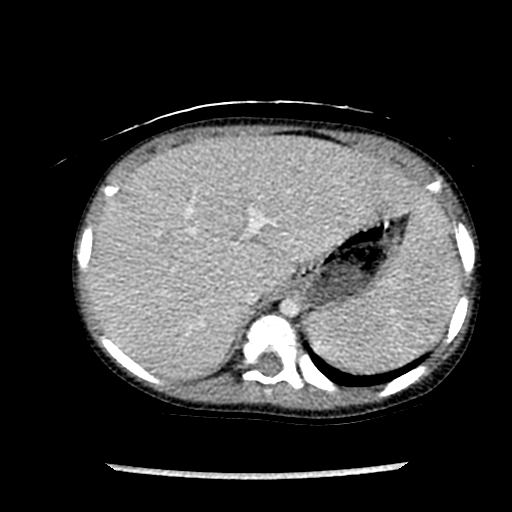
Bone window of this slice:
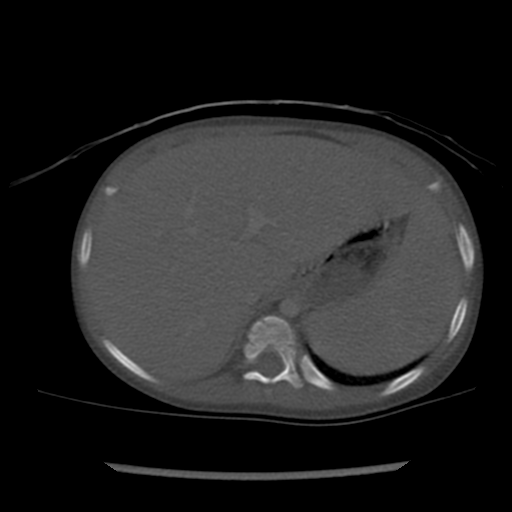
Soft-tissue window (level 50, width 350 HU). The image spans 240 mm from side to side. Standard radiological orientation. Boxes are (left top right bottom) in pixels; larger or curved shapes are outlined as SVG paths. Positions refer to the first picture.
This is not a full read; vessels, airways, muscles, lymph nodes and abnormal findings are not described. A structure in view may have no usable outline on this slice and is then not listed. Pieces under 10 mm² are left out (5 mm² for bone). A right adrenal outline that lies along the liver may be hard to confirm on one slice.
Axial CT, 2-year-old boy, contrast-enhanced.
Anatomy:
| Organ or tissue | Where |
|---|---|
| Spinal canal | outline M264 351L274 352L280 357L282 367L278 373L274 375H266L258 368V356L260 353Z |
| Left lung | outline M314 357H317L331 368L350 376H379L381 374H388L402 369L404 370L394 377L384 381H380L378 383H372L369 385H346L331 379L321 371L315 363Z |
| Liver | outline M256 135L311 137L372 156L420 186L441 207L447 221H442L427 208L417 207L347 229L311 259L294 267L278 287L251 305L227 353L213 369L187 378L153 373L136 362L111 337L98 318L91 291L90 264L101 218L121 185L156 155L195 140Z |
| Spleen | outline M415 210L428 213L442 226L451 240L459 265V293L444 330L421 354L397 367L353 373L332 365L313 347L308 334V317L368 295L394 265L410 214Z |
| Stomach | outline M379 221L394 224L397 238L383 274L367 292L326 309L307 307L292 298L287 284L293 273L319 260L346 234Z |
| Bones | (78 230 92 267); outline M104 339L109 340L117 346L124 354L149 374L155 381L154 382L144 379L121 364L108 351L102 341Z; (104 186 117 195); outline M266 316L282 318L292 330L296 351L294 366L301 381V387L295 388L284 379L274 383H264L256 379L248 380L243 376L247 372L258 371L262 375L272 378L284 368L282 358L271 347V344H268L256 356L253 362H249L245 356L244 347L249 341L248 334L250 329L254 323Z; outline M305 354L307 355L313 365L330 382L333 389L329 390L319 388L311 384L304 378L300 366V359Z; outline M420 367H422L424 370L411 383L393 393L386 395L381 394L389 384L396 378Z; (427 180 441 190); (447 298 467 341); outline M460 225H462L467 232L471 240L474 252L472 266L467 271L462 260L458 247V241L456 238L455 231Z |
| Skin surface | outline M233 114L290 116L366 126L413 144L450 174L475 226L482 260V285L477 317L467 347L453 369L432 390L380 411L336 419L197 411L165 403L140 391L116 375L95 353L78 320L71 279L74 238L93 189L108 167L143 138L190 120Z |